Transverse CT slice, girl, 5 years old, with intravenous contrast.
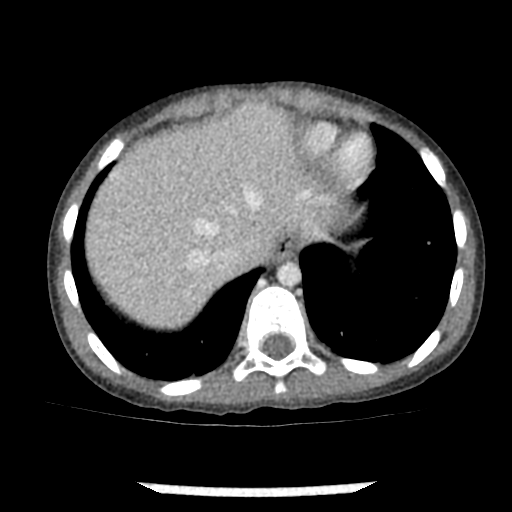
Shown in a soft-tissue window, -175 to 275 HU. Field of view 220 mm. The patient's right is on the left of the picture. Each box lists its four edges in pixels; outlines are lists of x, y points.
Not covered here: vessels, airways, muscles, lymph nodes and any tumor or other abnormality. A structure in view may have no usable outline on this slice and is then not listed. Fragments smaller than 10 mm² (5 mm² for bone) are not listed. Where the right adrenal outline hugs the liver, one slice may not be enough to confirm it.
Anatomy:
- Spinal canal: left=263, top=335, right=291, bottom=359
- Right lung: outline (102, 174) (83, 224) (81, 241) (85, 269) (103, 305) (128, 330) (144, 340) (163, 345) (173, 336) (179, 336) (191, 327) (223, 288) (258, 271) (233, 344) (225, 358) (212, 369) (200, 374) (192, 370) (179, 379) (148, 377) (117, 359) (88, 320) (72, 270) (72, 243) (85, 198)
- Left lung: outline (374, 125) (400, 138) (419, 157) (447, 201) (455, 241) (449, 292) (437, 324) (412, 351) (390, 361) (347, 357) (318, 336) (306, 310) (300, 266) (300, 257) (305, 250) (321, 248) (320, 251) (345, 273) (347, 280) (372, 287) (362, 270) (361, 258) (366, 247) (378, 235) (372, 231) (372, 225) (379, 209) (372, 196) (364, 190) (376, 169) (378, 157) (378, 145) (372, 132)
- Heart: outline (304, 117) (350, 124) (369, 135) (374, 149) (373, 167) (347, 195) (336, 195) (325, 189) (296, 158) (295, 124)
- Esophagus: left=273, top=232, right=297, bottom=260
- Liver: outline (256, 101) (273, 104) (291, 114) (294, 159) (324, 191) (346, 199) (346, 222) (326, 241) (306, 239) (293, 230) (280, 231) (272, 239) (268, 256) (248, 269) (241, 265) (241, 253) (237, 248) (219, 249) (210, 260) (219, 281) (189, 320) (168, 328) (133, 317) (104, 291) (88, 262) (86, 230) (96, 195) (122, 158) (140, 142) (200, 124) (237, 106)
- Bones: left=63, top=204, right=77, bottom=240; left=63, top=270, right=77, bottom=306; left=87, top=333, right=119, bottom=373; left=98, top=139, right=123, bottom=168; left=161, top=380, right=200, bottom=395; outline (272, 286) (283, 288) (294, 297) (303, 319) (307, 347) (324, 364) (325, 369) (317, 374) (307, 367) (296, 366) (280, 376) (263, 370) (254, 370) (238, 381) (234, 377) (234, 371) (246, 359) (249, 352) (246, 328) (252, 300) (262, 290) with a hole (277, 331) (285, 332) (296, 345) (290, 354) (279, 361) (268, 357) (258, 349) (259, 342) (265, 335); left=342, top=359, right=376, bottom=374; left=408, top=330, right=439, bottom=366; left=421, top=149, right=445, bottom=185; left=450, top=269, right=463, bottom=305; left=453, top=211, right=466, bottom=247
- Skin surface: outline (274, 80) (316, 82) (370, 98) (415, 125) (449, 159) (471, 198) (483, 239) (483, 296) (472, 334) (461, 352) (433, 376) (404, 391) (368, 401) (300, 410) (267, 409) (236, 415) (160, 411) (124, 401) (102, 389) (77, 366) (66, 350) (54, 320) (48, 289) (48, 248) (62, 194) (95, 143) (115, 124) (143, 106) (197, 86)